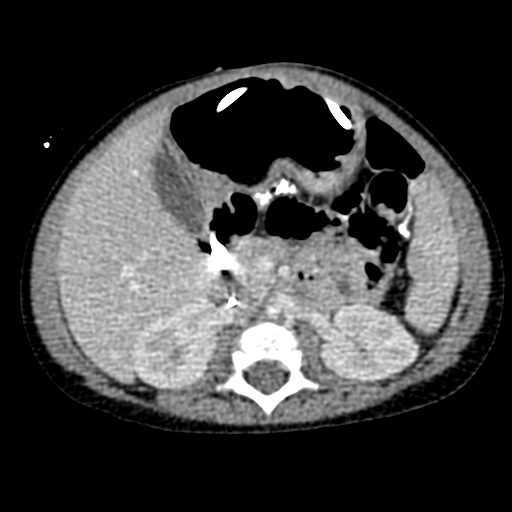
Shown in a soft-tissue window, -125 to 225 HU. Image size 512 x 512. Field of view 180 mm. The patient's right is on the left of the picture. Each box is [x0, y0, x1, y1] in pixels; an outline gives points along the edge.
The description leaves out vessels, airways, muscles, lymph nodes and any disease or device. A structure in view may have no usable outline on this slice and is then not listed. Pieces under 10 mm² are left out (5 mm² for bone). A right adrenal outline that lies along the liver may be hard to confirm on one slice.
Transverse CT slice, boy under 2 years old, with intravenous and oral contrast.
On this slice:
Spinal canal at [248, 365, 284, 393]. Liver at outline 164,108 167,111 163,138 152,148 147,159 149,194 160,212 191,238 193,252 215,280 227,289 228,295 218,299 185,301 142,326 130,347 130,364 135,378 125,382 96,365 74,338 60,295 58,251 70,201 84,175 123,133. The gallbladder is at outline 159,146 168,147 177,154 203,200 207,221 204,231 199,235 189,233 174,222 152,193 150,158 153,151. Spleen: outline 428,173 433,174 443,188 454,223 458,250 457,275 447,313 438,329 428,334 415,328 405,313 412,283 407,258 414,233 418,189. The stomach is at outline 255,73 281,76 306,84 347,102 357,110 361,120 359,156 353,171 340,186 326,193 314,193 290,170 281,168 265,187 250,192 202,179 190,169 168,132 170,109 212,86. Pancreas at outline 253,238 274,242 288,253 287,258 282,261 276,261 268,254 261,254 255,259 255,263 260,270 271,273 270,283 267,287 262,289 254,289 242,283 236,274 233,262 233,254 237,247 245,241. The duodenum is at outline 201,183 246,192 253,195 257,201 259,213 256,225 231,253 234,278 228,285 224,285 219,280 213,269 195,251 195,240 207,231 209,224 208,208 200,190. Small intestine at outline 382,171 397,172 407,181 406,205 395,229 401,254 393,285 378,306 352,302 338,306 329,315 304,306 284,289 291,273 290,253 282,244 262,233 264,210 278,196 292,196 318,206 356,177 367,180. Large intestine at [257, 176, 299, 207]; outline 367,115 377,116 390,124 407,139 426,162 425,169 412,185 413,209 407,222 410,233 407,239 399,232 398,228 408,207 409,182 397,170 373,171 367,167 364,161 364,118. The right kidney is at outline 191,303 209,303 216,310 216,342 205,371 195,382 182,387 159,388 149,384 138,375 132,363 137,336 162,315. Left kidney at outline 350,304 375,308 398,320 417,344 415,360 397,373 375,380 350,379 325,365 320,356 320,347 338,336 334,315 340,308. Skeleton at outline 263,323 275,324 291,333 296,342 294,348 301,353 299,372 306,380 317,385 315,388 301,387 285,396 269,413 247,395 233,389 226,391 216,389 218,384 222,384 236,372 232,355 236,351 243,350 240,342 242,334 with a hole 264,357 280,360 291,371 289,381 268,396 247,384 240,372 252,362. Outer skin contour: outline 268,62 322,66 375,88 419,120 469,177 493,221 505,276 501,322 488,355 460,389 436,403 381,419 303,431 264,434 163,431 123,421 74,401 48,378 39,365 28,343 20,313 22,256 30,228 46,194 86,139 142,95 170,82 218,68 240,68.